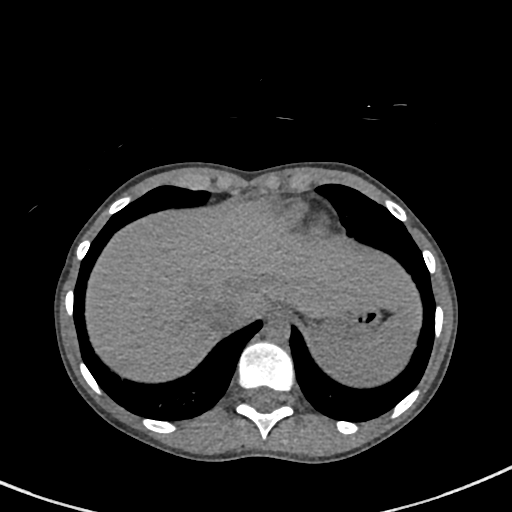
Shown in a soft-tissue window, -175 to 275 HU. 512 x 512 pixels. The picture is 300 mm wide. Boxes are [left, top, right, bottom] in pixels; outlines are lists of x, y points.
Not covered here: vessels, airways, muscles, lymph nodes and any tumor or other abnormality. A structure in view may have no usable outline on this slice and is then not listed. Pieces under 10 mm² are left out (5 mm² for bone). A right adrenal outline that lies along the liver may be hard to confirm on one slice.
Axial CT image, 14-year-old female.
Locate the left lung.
Outline 325,184 356,190 382,206 405,227 429,273 435,303 433,342 419,380 392,407 363,421 331,417 308,400 296,378 290,346 293,329 301,335 313,363 330,380 354,390 371,390 397,378 412,360 424,324 424,304 412,275 393,255 348,233 336,208 317,190; 32.6 cm².
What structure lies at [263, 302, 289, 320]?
Esophagus.
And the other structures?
- Right lung: outline 161,186 203,191 208,197 200,205 150,211 116,230 101,248 87,276 83,322 93,353 122,382 166,384 187,376 219,342 259,321 261,326 243,346 223,394 198,415 180,419 145,417 115,401 84,362 74,322 74,290 80,265 90,245 117,212; 31.7 cm²
- Liver: outline 243,201 270,206 278,225 296,237 319,240 345,236 392,258 417,290 421,305 419,329 416,331 403,313 376,306 312,318 285,301 270,300 261,307 257,316 219,339 194,367 179,377 144,382 125,377 111,368 98,355 90,340 85,302 92,270 112,237 128,224 159,212 223,207; 121.6 cm²
- Spinal canal: [249, 386, 278, 412]
- Heart: [274, 194, 334, 238]; 7.2 cm²
- Stomach: [304, 309, 381, 338]; 5.3 cm²
- Spleen: outline 394,314 401,314 407,320 413,333 414,346 402,369 379,385 353,387 334,379 319,365 308,346 306,328 322,338 355,339 371,333; 16.9 cm²
- Bones: [65, 291, 73, 314]; [77, 241, 89, 259]; [80, 364, 99, 393]; [109, 198, 129, 213]; [143, 419, 174, 433]; outline 242,404 253,408 258,413 261,414 269,414 274,410 284,406 289,407 292,410 292,413 277,420 269,429 266,436 263,438 257,424 246,415 239,413 237,411 237,407; [240, 343, 292, 390]; [337, 421, 357, 434]; [386, 201, 406, 220]; [392, 390, 418, 417]; [423, 250, 435, 272]; [436, 307, 443, 335]
- Skin surface: outline 182,162 206,162 243,170 297,162 346,164 382,184 420,222 439,248 451,274 457,302 457,326 451,356 437,389 407,423 377,444 336,461 304,463 271,457 201,461 168,453 128,435 109,423 84,399 66,370 56,335 56,290 70,249 92,216 124,183 152,168